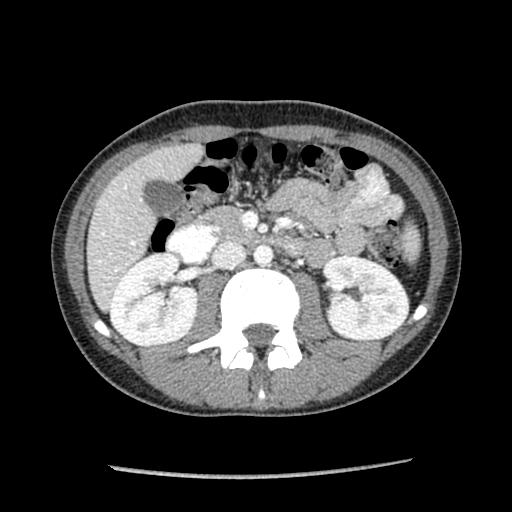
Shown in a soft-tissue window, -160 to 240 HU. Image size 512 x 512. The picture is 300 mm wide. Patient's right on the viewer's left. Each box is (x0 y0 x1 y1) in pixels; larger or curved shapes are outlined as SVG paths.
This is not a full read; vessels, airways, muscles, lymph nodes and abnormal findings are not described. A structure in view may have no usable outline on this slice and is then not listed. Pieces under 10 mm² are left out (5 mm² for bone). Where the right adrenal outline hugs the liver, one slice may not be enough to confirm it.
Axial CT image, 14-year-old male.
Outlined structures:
- Liver: outline M188 143H200L204 151L187 173L172 179L150 178L142 183L141 199L154 214L155 224L145 252L117 278L107 308L103 311L92 294L87 269L90 221L100 196L131 163L157 150Z; area 26.6 cm²
- Right kidney: outline M156 253L178 256L176 270L161 283V287L164 290L172 285L193 288L196 292V310L193 323L184 336L170 343L145 347L125 339L116 331L110 319V305L120 279L136 264Z; area 20.4 cm²
- Gallbladder: outline M152 179L169 180L179 186L185 192V201L170 215L157 216L155 212L143 200L142 187L146 181Z; area 4.3 cm²
- Large bowel: outline M227 137H235L238 140L235 155L228 163L231 186L227 197L174 228L165 241L166 249L164 251H152L150 243L159 222L163 219H171L189 199L182 181L202 162L206 155L207 144Z; outline M248 145H254L258 148L257 159L253 165H248L244 163L241 159L244 147Z; outline M276 142H281L285 144L288 149V158L283 164L274 163L270 155L272 144Z; outline M309 143L319 144L333 151L343 146L358 147L366 151L371 159L359 169L346 170L344 172L343 180L340 183L331 186L311 174L302 164L301 148Z; outline M389 218L394 219L398 222L397 245L401 261L398 267H392L388 265L375 255L370 249L364 234V230L367 227H379Z; area 24.9 cm²
- Duodenum: outline M192 222L217 226L222 231L220 240L207 259L200 264L185 263L182 261V258L178 253L167 248L168 240L174 230L179 226Z; outline M267 236L299 237L306 241V249L300 257H292L284 253L274 245L266 243L264 241V238Z; area 8.0 cm²
- Pancreas: outline M219 207L237 208L240 211V221L242 225L245 228L256 232L259 236L260 242L254 245L240 243L227 239L224 237V230L220 225L204 221L201 218L206 212Z; area 4.0 cm²
- Small bowel: outline M373 163L381 167L390 190L401 197L403 212L398 217L367 225L364 229L365 247L361 252L340 253L319 267L311 265L305 259L311 241L328 234L294 211L266 210L265 200L282 183L295 176L308 177L331 190H339Z; area 24.6 cm²
- Left kidney: outline M341 257H358L377 264L391 272L402 285L408 301V313L404 321L385 337L352 338L339 334L332 327L328 318L332 290L325 286L328 278L323 271L328 263Z; area 19.0 cm²
- Spleen: outline M407 222L415 224L418 227L421 235V247L419 255L414 263H410L406 259L400 241L402 231Z; area 2.3 cm²
- Bone: (94 322 108 335); outline M262 268L280 273L294 286L299 307L292 329L301 359L292 368L271 369L268 355L276 347L272 340L279 330L261 321L249 324L241 331L248 342L245 350L253 356L248 369L223 367L218 345L189 352L190 346L220 331V303L224 290L240 274Z; (414 306 426 319)
- Body surface (skin): outline M200 100H304L341 108L393 132L433 169L449 196L459 226V280L449 314L434 342L397 381L365 399L321 413L291 417L183 415L153 407L123 393L105 380L81 353L62 316L52 275V233L62 201L83 168L115 138L164 110Z